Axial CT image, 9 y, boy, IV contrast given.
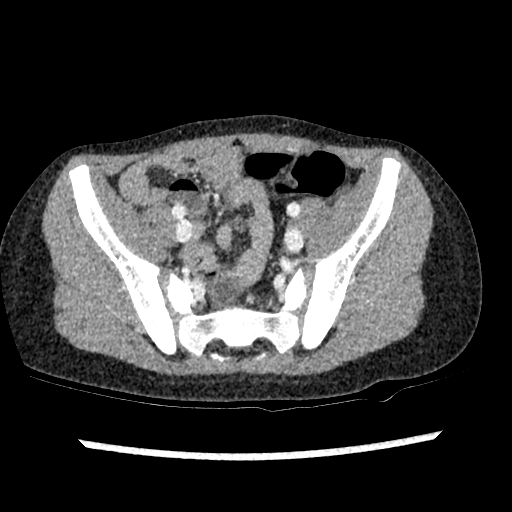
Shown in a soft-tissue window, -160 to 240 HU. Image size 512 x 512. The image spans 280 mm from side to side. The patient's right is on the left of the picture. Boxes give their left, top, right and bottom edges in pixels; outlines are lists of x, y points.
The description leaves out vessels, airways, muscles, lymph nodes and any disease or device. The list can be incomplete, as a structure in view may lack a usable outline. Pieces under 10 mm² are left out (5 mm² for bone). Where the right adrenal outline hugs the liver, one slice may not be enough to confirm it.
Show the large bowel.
Outline (316, 148) (338, 155) (347, 170) (344, 183) (329, 197) (290, 192) (274, 195) (249, 175) (243, 166) (244, 158) (252, 152) (293, 152).
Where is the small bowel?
Outline (228, 150) (237, 150) (242, 155) (243, 171) (265, 192) (274, 236) (257, 282) (236, 299) (217, 304) (180, 259) (180, 249) (192, 235) (192, 224) (182, 205) (178, 201) (137, 205) (120, 194) (117, 181) (126, 168) (153, 154) (171, 154) (178, 160) (192, 162).
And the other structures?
Bone: outline (80, 165) (88, 167) (92, 189) (101, 211) (118, 239) (134, 255) (159, 269) (157, 282) (174, 330) (173, 353) (162, 351) (145, 330) (119, 270) (85, 228) (79, 216) (69, 172); outline (299, 269) (304, 277) (306, 296) (298, 307) (290, 311) (297, 318) (299, 335) (282, 353) (265, 336) (258, 336) (247, 345) (229, 345) (221, 338) (213, 337) (204, 345) (199, 355) (180, 342) (179, 323) (188, 314) (176, 311) (167, 296) (170, 274) (191, 286) (193, 303) (189, 306) (195, 316) (234, 308) (277, 314) (286, 302) (283, 294); left=212, top=354, right=223, bottom=361; outline (384, 158) (393, 158) (400, 164) (389, 217) (356, 262) (333, 323) (315, 347) (307, 348) (301, 340) (302, 329) (317, 261) (337, 251) (360, 225) (374, 196)
Body surface (skin): outline (262, 114) (296, 118) (350, 134) (399, 142) (420, 154) (444, 179) (467, 214) (481, 269) (481, 305) (477, 324) (457, 357) (423, 377) (387, 381) (351, 395) (312, 401) (203, 403) (161, 400) (81, 385) (31, 368) (20, 353) (1, 299) (0, 241) (1, 230) (40, 173) (57, 157) (79, 146) (129, 140) (202, 120)